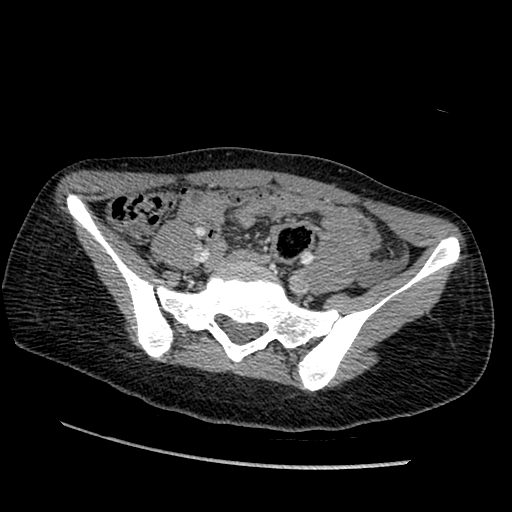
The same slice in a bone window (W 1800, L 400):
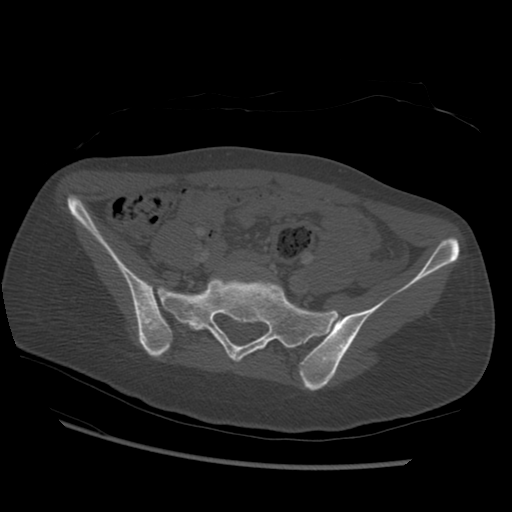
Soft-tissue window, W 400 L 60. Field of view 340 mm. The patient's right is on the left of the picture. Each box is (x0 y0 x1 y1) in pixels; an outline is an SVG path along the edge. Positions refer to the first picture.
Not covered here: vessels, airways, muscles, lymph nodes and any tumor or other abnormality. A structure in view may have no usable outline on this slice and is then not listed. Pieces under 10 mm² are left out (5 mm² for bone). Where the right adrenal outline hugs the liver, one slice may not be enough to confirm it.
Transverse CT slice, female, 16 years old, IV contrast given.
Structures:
Small intestine: outline M272 184L299 196L363 212L379 232L380 248L369 259L360 260L337 245L319 240L316 227L321 217L316 211L282 216L272 222L266 216H259L251 226L243 228L230 206L225 211L221 228L227 246L224 256L235 249L245 248L269 254L270 260L257 263L234 259L207 272L205 262L210 251L205 229L175 215L181 188L243 190Z. Large intestine at outline M168 189L177 190V204L165 216L164 223L146 245H132L107 221L105 208L112 198L132 193Z; (270 221 315 264). Skeleton: outline M70 195L80 200L100 234L126 267L152 286L160 313L171 330L170 345L158 357L150 355L139 342L137 322L127 282L105 248L70 213L67 205V199Z; outline M450 237L458 241L457 259L394 294L369 315L334 375L325 385L314 390L304 387L299 364L323 340L324 335L313 336L291 348L275 338L263 348L234 361L208 329L195 330L180 322L163 307L157 293L162 286L177 293L197 294L219 278L244 282L261 280L279 285L287 300L299 308L314 312L334 309L342 318L374 306L401 288L419 272L440 242Z with a hole M216 313L237 321H262L268 330L247 344L237 345L213 320Z. The outer skin contour is at outline M222 146L303 154L339 162L392 188L435 202L460 217L479 248L493 305L491 350L474 385L456 399L412 417L367 423L343 431L280 433L206 423L157 409L31 353L17 343L1 296V274L32 203L58 171L92 158L161 156Z.